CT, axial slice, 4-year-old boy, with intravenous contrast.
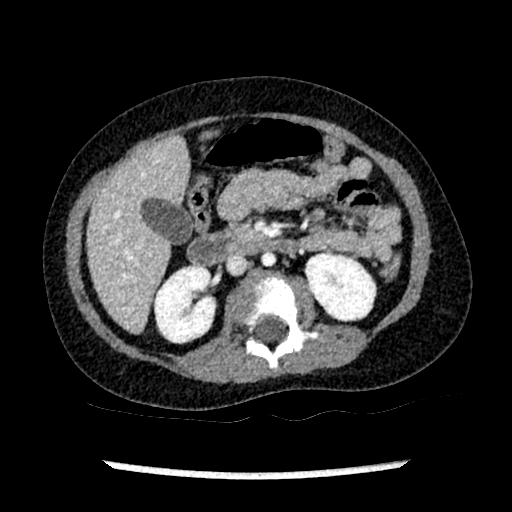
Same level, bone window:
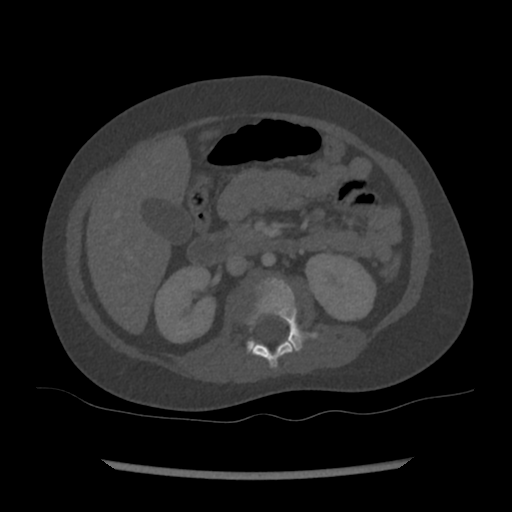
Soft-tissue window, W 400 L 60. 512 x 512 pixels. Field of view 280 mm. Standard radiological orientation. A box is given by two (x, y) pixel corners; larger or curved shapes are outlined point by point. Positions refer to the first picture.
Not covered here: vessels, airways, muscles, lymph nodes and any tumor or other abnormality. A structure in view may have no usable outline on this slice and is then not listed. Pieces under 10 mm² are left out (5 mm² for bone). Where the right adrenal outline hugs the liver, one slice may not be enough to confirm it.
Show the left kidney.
Outline (318, 253) (332, 253) (351, 258) (369, 273) (375, 286) (375, 295) (372, 307) (364, 317) (352, 321) (341, 320) (329, 314) (320, 305) (306, 276) (306, 264) (309, 258).
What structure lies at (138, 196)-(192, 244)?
Gallbladder.
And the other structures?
- Liver: outline (175, 135) (184, 139) (189, 157) (189, 176) (181, 203) (154, 194) (142, 194) (135, 203) (139, 219) (169, 245) (169, 254) (143, 330) (132, 334) (109, 315) (92, 281) (86, 247) (89, 215) (98, 190) (122, 165) (149, 146); (199, 128)-(220, 141)
- Right kidney: outline (188, 265) (203, 267) (209, 271) (208, 289) (216, 300) (215, 314) (211, 326) (203, 335) (184, 343) (173, 343) (163, 337) (158, 330) (154, 314) (154, 299) (161, 285) (176, 271)
- Duodenum: (186, 229)-(234, 266); (239, 239)-(296, 255)
- Large intestine: outline (260, 117) (284, 118) (317, 128) (340, 139) (346, 146) (345, 154) (320, 171) (296, 160) (220, 171) (214, 178) (209, 198) (209, 230) (203, 234) (196, 233) (186, 193) (200, 166) (203, 152) (222, 134); outline (396, 250) (399, 250) (402, 254) (399, 270) (394, 280) (385, 282) (380, 277) (380, 267) (391, 259) (393, 253)
- Small intestine: outline (357, 155) (371, 161) (373, 168) (368, 181) (379, 198) (385, 204) (396, 204) (401, 209) (402, 239) (389, 247) (391, 255) (386, 261) (329, 250) (298, 251) (299, 238) (323, 228) (366, 233) (368, 222) (365, 216) (338, 209) (324, 200) (310, 201) (298, 208) (253, 212) (239, 221) (222, 219) (217, 214) (218, 196) (242, 170) (266, 167) (300, 175) (316, 175) (334, 165) (347, 166)
- Pancreas: (226, 242)-(238, 251); (234, 223)-(267, 242)
- Bones: outline (273, 277) (283, 280) (290, 287) (296, 308) (295, 321) (299, 329) (303, 333) (311, 334) (315, 332) (317, 335) (315, 337) (306, 337) (302, 341) (302, 346) (298, 351) (293, 350) (281, 355) (277, 358) (277, 365) (270, 367) (269, 362) (265, 358) (248, 352) (247, 342) (253, 340) (256, 343) (264, 345) (273, 353) (287, 339) (290, 326) (284, 319) (274, 313) (260, 313) (253, 323) (248, 322) (257, 312) (256, 304) (262, 296) (262, 291) (257, 286) (260, 285) (263, 287) (263, 282)
- Skin surface: outline (245, 76) (293, 78) (331, 88) (369, 106) (407, 136) (437, 178) (462, 234) (472, 276) (467, 316) (454, 341) (438, 358) (414, 375) (385, 387) (363, 391) (290, 390) (198, 412) (160, 409) (128, 401) (105, 390) (80, 370) (64, 348) (54, 326) (42, 262) (44, 231) (54, 196) (79, 150) (124, 111) (180, 86)